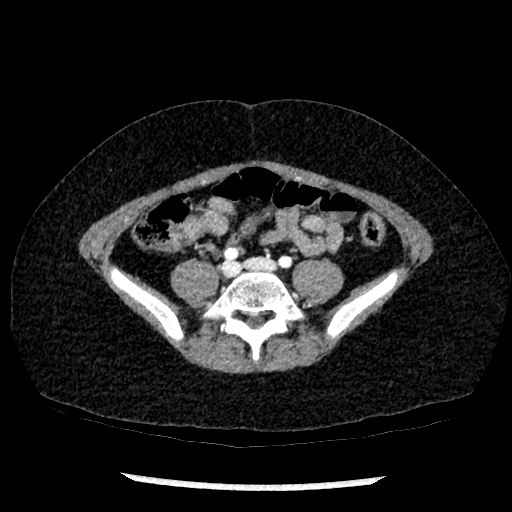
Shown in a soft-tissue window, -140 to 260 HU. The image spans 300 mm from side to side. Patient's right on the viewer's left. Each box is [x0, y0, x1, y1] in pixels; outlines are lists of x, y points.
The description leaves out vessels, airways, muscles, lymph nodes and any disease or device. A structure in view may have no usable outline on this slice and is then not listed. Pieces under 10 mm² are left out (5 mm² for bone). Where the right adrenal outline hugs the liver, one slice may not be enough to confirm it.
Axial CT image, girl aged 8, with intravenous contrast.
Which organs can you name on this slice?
Small intestine and large intestine.
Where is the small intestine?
Outline 250,165 265,167 290,180 313,184 331,192 347,192 356,199 357,214 345,228 336,254 304,257 293,244 285,241 256,245 258,233 277,224 276,207 270,201 250,197 244,197 237,203 239,216 228,220 227,233 214,236 202,232 198,207 208,201 211,194 209,186 233,170.
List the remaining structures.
- Large intestine: outline 179,191 189,194 195,203 201,223 198,238 184,249 172,253 160,254 144,250 135,242 130,233 133,222 157,202; outline 267,203 270,203 274,208 273,215 268,222 261,226 250,237 238,243 229,244 226,242 228,236 236,227 253,211; [359, 211, 387, 247]
- Bones: outline 114,269 116,269 132,283 165,304 174,313 182,333 181,338 175,339 169,335 161,322 143,304 126,291 119,288 113,282 111,278 111,272; outline 250,272 270,274 277,278 302,315 295,319 287,319 285,331 269,335 260,344 256,360 252,357 252,347 247,341 235,333 228,333 221,329 227,321 224,316 204,315 236,278 with a hole 234,309 254,313 271,309 276,316 259,329 251,329 243,322 230,317; outline 394,272 397,277 394,285 390,290 365,307 335,336 333,337 328,333 328,327 334,315 340,308 376,286
- Skin surface: outline 276,99 334,104 378,121 432,162 480,215 510,267 510,298 489,358 472,389 457,399 396,415 302,432 165,428 126,423 61,405 44,395 24,363 10,319 14,258 24,230 40,203 94,148 144,116 202,100 262,102